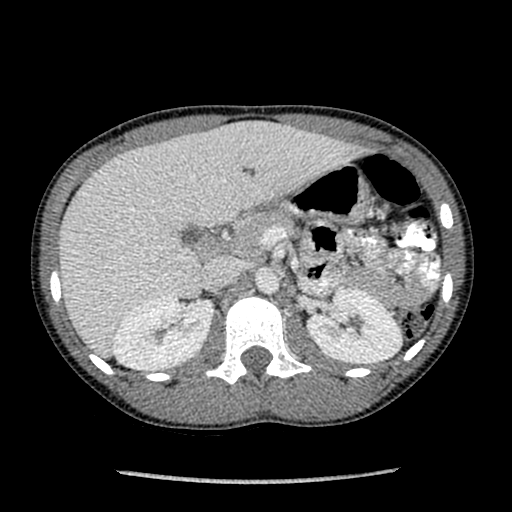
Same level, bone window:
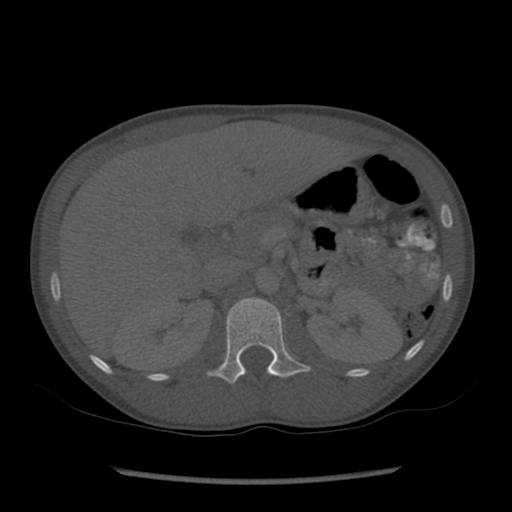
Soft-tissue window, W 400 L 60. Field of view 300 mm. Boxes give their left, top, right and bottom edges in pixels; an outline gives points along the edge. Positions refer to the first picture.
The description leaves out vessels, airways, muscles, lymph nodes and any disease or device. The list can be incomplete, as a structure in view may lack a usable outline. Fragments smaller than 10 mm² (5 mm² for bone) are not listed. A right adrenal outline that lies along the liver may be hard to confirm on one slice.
CT, axial slice, 12-year-old male, with intravenous and oral contrast.
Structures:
| Structure | Location |
|---|---|
| Liver | outline (242, 121) (273, 122) (365, 146) (371, 151) (320, 173) (230, 223) (182, 227) (178, 233) (179, 240) (193, 248) (200, 261) (201, 293) (183, 297) (165, 291) (136, 303) (123, 314) (112, 332) (111, 357) (100, 357) (82, 341) (64, 304) (58, 238) (69, 204) (97, 169) (122, 152) |
| Right kidney | outline (164, 294) (173, 294) (182, 302) (209, 299) (213, 303) (214, 311) (203, 345) (191, 359) (174, 367) (139, 370) (122, 364) (113, 352) (118, 326) (135, 307) |
| Gallbladder | left=181, top=227, right=203, bottom=246 |
| Pancreas | outline (258, 213) (287, 213) (291, 216) (294, 224) (294, 233) (292, 235) (288, 234) (284, 225) (280, 222) (269, 226) (261, 233) (258, 242) (266, 255) (266, 261) (263, 264) (253, 264) (247, 261) (238, 251) (236, 244) (237, 232) (240, 225) (248, 217) |
| Spinal canal | left=241, top=346, right=271, bottom=370 |
| Stomach | outline (348, 163) (357, 167) (370, 189) (371, 212) (364, 223) (352, 224) (313, 216) (298, 217) (290, 211) (276, 209) (273, 206) (274, 202) |
| Small intestine | outline (310, 220) (374, 229) (396, 248) (437, 253) (441, 264) (437, 292) (424, 303) (389, 308) (374, 294) (360, 287) (343, 287) (329, 293) (307, 289) (298, 276) (298, 258) (302, 228) |
| Left kidney | outline (344, 289) (367, 292) (395, 319) (401, 332) (402, 345) (392, 357) (367, 364) (343, 363) (325, 355) (313, 341) (306, 328) (307, 320) (313, 314) (328, 311) (333, 295) |
| Large intestine | outline (376, 153) (391, 156) (409, 170) (418, 181) (435, 222) (438, 236) (435, 249) (424, 251) (405, 247) (398, 242) (397, 232) (403, 220) (404, 211) (384, 201) (375, 193) (360, 166) (366, 156); left=397, top=302, right=435, bottom=345 |
| Skeleton | left=50, top=273, right=60, bottom=299; left=90, top=355, right=111, bottom=373; left=148, top=373, right=167, bottom=381; outline (243, 298) (260, 298) (275, 306) (281, 316) (283, 340) (287, 350) (298, 362) (309, 367) (307, 371) (286, 377) (271, 375) (267, 367) (272, 360) (272, 354) (267, 348) (256, 344) (241, 353) (240, 361) (245, 372) (232, 383) (207, 374) (208, 371) (215, 370) (224, 360) (226, 317) (230, 308); left=347, top=368, right=368, bottom=377; left=405, top=341, right=423, bottom=359; left=440, top=204, right=452, bottom=227; left=442, top=275, right=451, bottom=300 |
| Outer skin contour | outline (205, 104) (307, 104) (368, 114) (396, 126) (420, 142) (453, 179) (467, 211) (473, 240) (473, 281) (469, 301) (454, 336) (439, 358) (411, 387) (380, 411) (358, 421) (328, 427) (293, 427) (273, 423) (221, 431) (157, 427) (126, 415) (98, 394) (69, 366) (48, 335) (32, 292) (30, 250) (38, 206) (56, 171) (83, 144) (122, 122) (167, 108) |